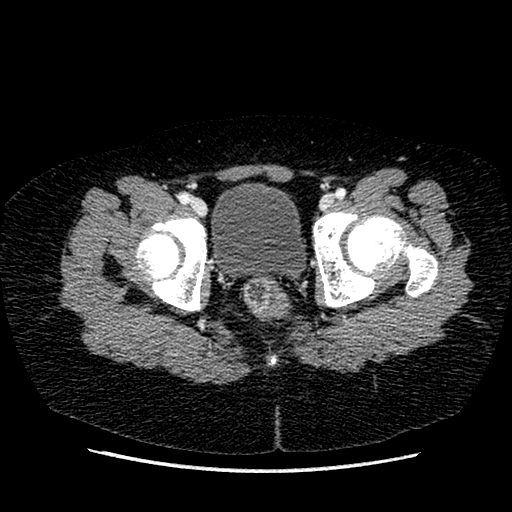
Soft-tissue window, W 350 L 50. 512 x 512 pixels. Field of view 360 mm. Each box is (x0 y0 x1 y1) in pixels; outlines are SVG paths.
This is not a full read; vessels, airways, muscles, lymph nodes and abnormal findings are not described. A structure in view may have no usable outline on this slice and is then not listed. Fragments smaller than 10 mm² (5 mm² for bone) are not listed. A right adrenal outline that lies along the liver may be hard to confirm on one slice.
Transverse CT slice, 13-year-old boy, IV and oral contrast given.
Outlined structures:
- Urinary bladder: outline M241 184L270 186L292 200L299 217L305 258V268L300 273L264 271L231 276L218 267L211 234L212 212L224 192Z; 36.5 cm²
- Rectum: outline M256 275H269L280 285L291 302V313L288 317L277 320H261L250 312L243 298V287L250 278Z; 8.6 cm²
- Right femoral head: outline M153 235H164L168 237L173 242L177 253L175 266L169 273L162 276H154L144 272L141 269L137 259V250L140 243L147 237Z; 6.8 cm²
- Left femoral head: outline M377 217L393 220L404 230L406 244L413 248L423 249L434 258L437 264L435 277L431 285L422 293L415 296L407 293L406 286L410 278L411 266L409 258L402 253L388 269L379 273L365 271L353 263L348 250V238L351 231L357 225Z; 18.4 cm²
- Other bones: outline M188 218L196 220L203 227L205 234L206 251L200 286L199 308L194 310L182 309L164 301L155 293L152 287L155 281L174 279L183 266L186 256L185 246L176 236L171 234L170 231L156 230L153 226L160 222L164 224L169 220Z; outline M332 212L351 213L357 216L345 227L337 243L342 259L349 268L354 273L371 278L374 282L373 289L366 296L340 306L328 305L325 301L313 232L315 223Z
- Skin surface: outline M256 114L319 116L354 122L392 136L464 150L483 159L495 170L510 217V294L487 363L468 397L448 418L382 443L343 451L218 457L154 447L108 433L62 415L41 394L20 354L1 294V217L9 199L30 180L63 162L124 148L184 124Z